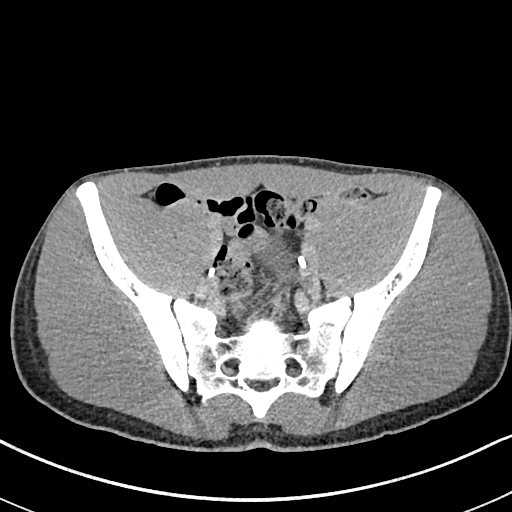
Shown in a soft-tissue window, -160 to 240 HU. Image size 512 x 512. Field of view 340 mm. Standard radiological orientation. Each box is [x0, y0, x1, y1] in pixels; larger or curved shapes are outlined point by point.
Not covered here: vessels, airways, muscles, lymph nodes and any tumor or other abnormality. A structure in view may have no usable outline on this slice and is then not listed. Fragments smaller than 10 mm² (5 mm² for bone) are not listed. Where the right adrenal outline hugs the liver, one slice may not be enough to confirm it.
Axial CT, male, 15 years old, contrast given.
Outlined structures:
| Structure | Location |
|---|---|
| Large bowel | outline 164,180 173,182 178,185 187,192 188,196 184,200 174,205 161,208 154,206 149,200 150,196 154,188; outline 249,222 260,226 268,234 268,237 264,245 251,256 253,292 242,314 235,317 230,307 221,298 212,261 217,248 223,243 228,243 236,232; outline 352,185 360,186 371,196 371,199 359,205 326,207 315,216 301,222 294,229 266,227 263,224 262,216 254,208 254,196 261,189 275,190 286,196 293,203 296,203 303,198 318,199 337,188 |
| Small bowel | outline 246,194 250,195 252,198 252,206 257,219 254,221 244,222 231,235 228,235 224,231 222,222 217,216 200,208 195,202 196,198 198,197 229,198 232,196 |
| Bladder | outline 273,234 277,234 283,240 293,256 298,273 298,281 296,283 287,283 277,277 263,264 258,257 258,254 |
| Bone | outline 86,182 95,185 113,242 132,273 148,287 171,296 169,305 174,317 173,306 178,298 211,311 216,318 214,334 217,337 222,333 242,336 260,320 272,322 282,334 292,337 305,334 310,329 308,314 343,296 350,299 348,307 352,311 354,294 379,283 401,257 427,188 435,187 441,195 435,207 422,264 385,310 362,366 349,384 340,392 336,391 338,368 325,382 319,395 311,397 299,392 284,392 259,418 251,405 235,393 224,392 203,401 203,396 197,391 197,380 192,375 187,375 185,391 173,380 137,306 110,279 99,262 83,207 76,195 79,186 with a hole 231,356 241,361 240,370 234,377 225,376 219,368 with a hole 289,356 302,366 302,373 297,378 288,376 284,371 283,361 with a hole 275,376 280,378 280,382 266,392 254,391 243,381 245,377 |
| Body surface (skin) | outline 245,154 307,156 411,170 433,176 453,188 479,219 510,286 510,360 493,388 467,407 401,433 346,447 293,453 261,448 198,452 158,447 78,425 34,398 21,382 14,365 10,315 24,259 60,197 76,181 96,172 |